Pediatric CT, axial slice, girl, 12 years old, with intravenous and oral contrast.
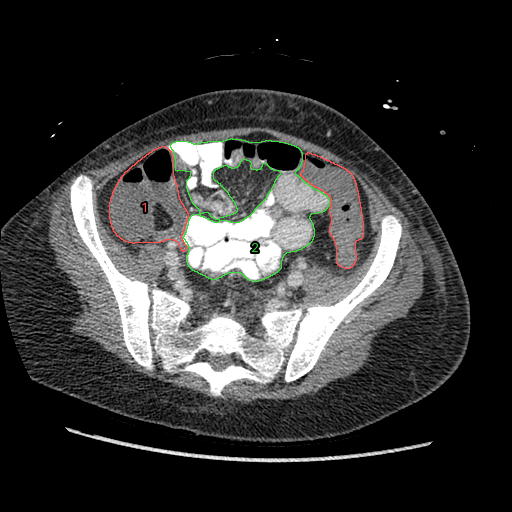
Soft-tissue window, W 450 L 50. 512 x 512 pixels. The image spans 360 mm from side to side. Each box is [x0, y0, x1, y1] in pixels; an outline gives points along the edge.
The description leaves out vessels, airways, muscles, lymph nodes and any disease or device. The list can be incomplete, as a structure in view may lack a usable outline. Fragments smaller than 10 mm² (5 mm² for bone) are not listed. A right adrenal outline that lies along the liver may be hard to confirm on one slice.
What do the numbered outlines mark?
1: large intestine
2: small intestine
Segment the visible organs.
| Organ or tissue | Where |
|---|---|
| Small intestine | outline 230,138 249,142 279,141 298,147 302,161 295,173 329,199 324,211 312,213 309,217 314,228 312,241 301,249 287,252 282,258 281,268 258,281 249,280 239,272 211,279 192,270 186,261 189,248 183,236 190,216 199,211 186,188 190,172 175,170 170,144 175,141 196,144 with a hole 243,159 251,163 251,169 260,169 265,163 280,173 266,197 248,216 238,222 220,220 220,217 235,213 237,208 228,192 213,178 213,172 224,165 237,167 with a hole 204,212 219,220 215,222 201,216; about 69.8 cm² on this slice |
| Large intestine | outline 161,146 171,151 178,195 188,213 181,236 186,245 183,251 172,239 160,242 125,241 116,235 110,223 109,202 118,180 138,160; outline 307,152 345,168 355,180 361,207 363,236 355,242 356,260 350,268 341,267 336,263 336,246 329,232 330,197 300,175; about 46.0 cm² on this slice |
| Skeleton | outline 80,176 90,181 96,229 107,256 122,275 131,281 136,280 147,285 150,368 140,364 128,350 123,337 118,304 110,283 77,230 70,196 71,187; outline 153,290 165,292 188,305 188,312 178,323 179,330 197,330 215,317 227,317 239,324 251,339 264,345 269,336 262,318 267,313 300,309 301,315 292,339 283,348 284,359 272,377 263,375 236,351 214,353 204,347 190,361 172,363 168,370 164,363 166,358 158,351 160,345 155,347 157,334 151,325; outline 199,362 207,363 214,371 217,372 223,371 232,365 240,366 252,372 253,376 254,375 257,378 268,381 264,382 263,380 257,381 249,378 240,378 232,380 220,390 219,394 215,394 210,390 210,383 204,377 195,372 188,371 185,368 189,365; outline 387,216 396,219 401,227 396,254 389,273 338,324 313,367 294,380 287,381 285,379 287,364 297,340 300,323 308,313 308,308 316,305 335,305 363,279 377,253 382,220 |
| Outer skin contour | outline 240,88 305,96 333,108 358,126 389,155 418,190 449,244 465,286 469,304 469,337 465,353 454,372 420,401 346,435 296,443 226,441 128,419 39,384 28,371 12,332 1,294 1,228 63,172 120,130 187,98 |